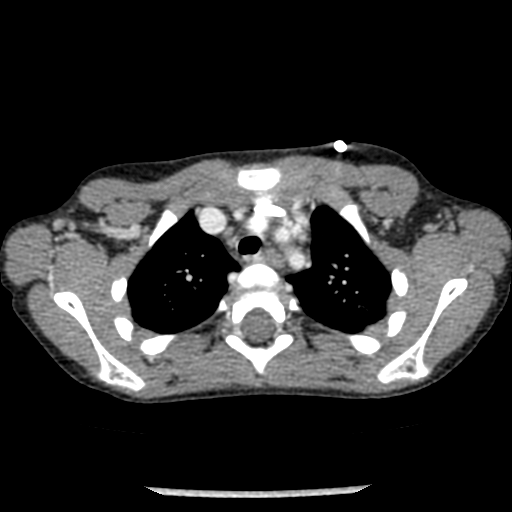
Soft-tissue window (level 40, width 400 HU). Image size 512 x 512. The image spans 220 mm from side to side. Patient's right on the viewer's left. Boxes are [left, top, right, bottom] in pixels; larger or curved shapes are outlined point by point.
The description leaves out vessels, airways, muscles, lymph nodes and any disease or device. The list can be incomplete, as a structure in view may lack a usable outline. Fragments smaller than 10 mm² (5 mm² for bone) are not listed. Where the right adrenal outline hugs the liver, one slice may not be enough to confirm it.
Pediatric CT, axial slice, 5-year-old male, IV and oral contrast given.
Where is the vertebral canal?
At [243, 310, 274, 343].
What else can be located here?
- Right lung: outline 190,210 200,226 226,242 242,262 240,268 230,275 227,292 208,319 186,331 154,333 132,319 127,301 128,278 141,256
- Left lung: outline 322,206 333,210 351,226 389,277 390,288 383,314 356,331 336,329 311,317 302,307 290,280 312,264 312,215
- Esophagus: [262, 246, 284, 268]
- Bone: outline 65,291 75,294 81,302 89,325 99,343 110,355 139,377 144,383 143,386 137,390 132,388 122,389 115,384 107,383 99,376 101,368 98,360 98,353 87,331 69,312 61,308 53,298 55,294; [111, 278, 126, 301]; [114, 317, 132, 340]; [141, 335, 173, 355]; [149, 210, 176, 245]; [220, 302, 225, 308]; outline 283,334 289,335 292,338 292,341 286,347 273,355 266,362 261,372 257,370 250,359 233,348 226,341 226,338 229,335 235,335 243,343 252,349 260,348 266,350 274,344 278,336; outline 258,263 267,266 276,274 277,281 268,290 275,293 283,306 285,317 283,321 277,322 264,308 255,306 248,310 239,322 234,323 232,321 233,305 247,293 264,291 267,289 264,285 258,284 250,287 243,287 237,280 238,276 247,267; [238, 168, 280, 190]; [290, 301, 296, 309]; [340, 205, 368, 241]; [350, 335, 379, 354]; outline 457,278 463,278 467,282 467,285 465,289 441,311 423,346 423,359 428,371 427,373 424,376 409,380 381,381 378,378 379,373 392,360 414,345 422,336 432,320 443,287 451,279; [387, 311, 405, 336]; [392, 269, 408, 296]
- Body surface (skin): outline 333,141 362,142 392,150 441,189 483,205 510,223 510,299 473,350 446,375 421,389 373,399 251,395 165,403 127,401 86,386 65,372 26,328 1,287 1,234 21,220 53,208 99,169 121,163 166,160 209,152 298,147